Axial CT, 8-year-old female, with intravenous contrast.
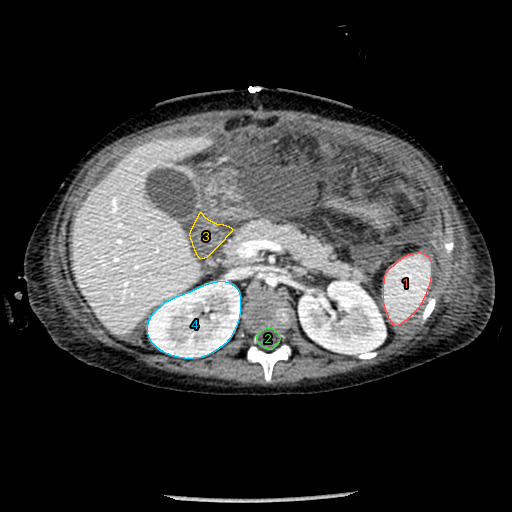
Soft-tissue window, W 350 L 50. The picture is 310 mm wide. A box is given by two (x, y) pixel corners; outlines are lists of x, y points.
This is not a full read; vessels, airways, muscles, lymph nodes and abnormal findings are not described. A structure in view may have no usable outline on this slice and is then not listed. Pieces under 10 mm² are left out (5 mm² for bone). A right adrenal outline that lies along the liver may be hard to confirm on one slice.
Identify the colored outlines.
1: spleen
2: spinal canal
3: duodenum
4: right kidney
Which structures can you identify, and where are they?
Liver: outline (182, 137) (209, 138) (212, 141) (181, 161) (160, 160) (145, 178) (143, 190) (147, 199) (180, 228) (200, 273) (189, 286) (154, 304) (128, 333) (116, 335) (91, 307) (77, 283) (72, 261) (74, 223) (97, 185) (132, 151) (155, 140)
Gallbladder: outline (164, 162) (188, 167) (199, 182) (199, 208) (195, 216) (188, 221) (177, 221) (158, 207) (146, 193) (145, 184) (148, 177) (157, 165)
Right kidney: outline (217, 281) (231, 283) (240, 294) (239, 319) (227, 342) (207, 355) (193, 358) (170, 355) (157, 348) (147, 334) (147, 324) (152, 313) (176, 296)
Duodenum: outline (200, 212) (209, 220) (217, 224) (229, 226) (233, 229) (225, 239) (207, 257) (204, 258) (199, 258) (197, 256) (189, 235) (190, 230)
Stomach: outline (228, 166) (233, 166) (240, 170) (236, 181) (238, 195) (245, 204) (258, 212) (259, 215) (236, 222) (223, 222) (209, 217) (204, 213) (203, 192) (206, 179) (214, 171)
Pancreas: outline (259, 219) (269, 220) (275, 224) (293, 224) (302, 233) (312, 235) (322, 243) (330, 245) (339, 259) (363, 274) (363, 281) (335, 277) (307, 267) (291, 255) (281, 243) (268, 238) (246, 239) (236, 247) (238, 257) (256, 256) (259, 257) (258, 259) (242, 265) (225, 266) (222, 263) (221, 254) (226, 244) (243, 227)
Spinal canal: outline (265, 328) (274, 329) (280, 337) (279, 342) (272, 349) (263, 347) (258, 343) (256, 339) (257, 334)
Left kidney: outline (338, 280) (359, 285) (377, 306) (385, 325) (386, 336) (376, 348) (355, 354) (340, 353) (316, 343) (304, 330) (298, 316) (298, 305) (306, 294) (310, 294) (333, 320) (339, 321) (344, 318) (340, 305) (331, 300) (327, 293) (328, 284)
Spleen: outline (417, 252) (425, 254) (431, 261) (429, 286) (419, 307) (402, 323) (394, 325) (388, 318) (383, 304) (384, 275) (398, 260) (408, 254)
Bones: outline (285, 345) (289, 348) (287, 358) (279, 359) (273, 365) (271, 369) (271, 375) (267, 380) (264, 374) (263, 366) (259, 362) (254, 362) (248, 358) (248, 352) (250, 348) (255, 347) (259, 351) (266, 354) (271, 354); (359, 352)-(375, 358); (423, 299)-(434, 318)
Skin surface: outline (251, 87) (315, 94) (379, 116) (406, 132) (441, 166) (475, 220) (493, 267) (495, 296) (491, 315) (471, 342) (411, 369) (344, 389) (301, 395) (215, 395) (164, 389) (133, 381) (81, 361) (50, 337) (23, 298) (24, 257) (36, 224) (71, 170) (110, 131) (160, 102) (198, 92)